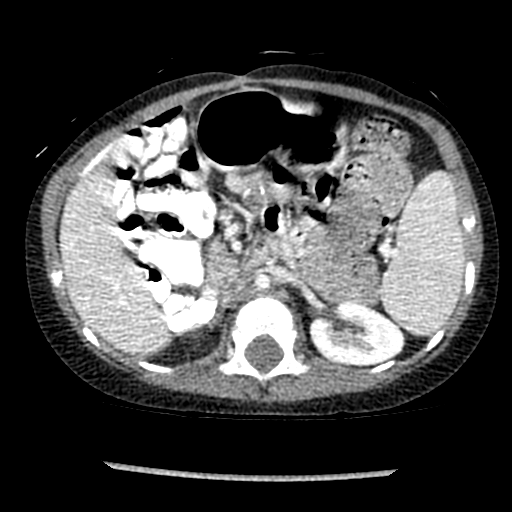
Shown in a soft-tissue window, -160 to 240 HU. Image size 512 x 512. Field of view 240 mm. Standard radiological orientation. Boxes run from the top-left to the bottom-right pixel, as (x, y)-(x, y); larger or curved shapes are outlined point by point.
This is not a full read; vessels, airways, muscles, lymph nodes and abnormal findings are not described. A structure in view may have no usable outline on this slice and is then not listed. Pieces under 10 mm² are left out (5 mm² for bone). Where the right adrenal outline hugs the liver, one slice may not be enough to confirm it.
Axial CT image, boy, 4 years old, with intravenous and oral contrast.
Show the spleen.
Outline (437, 170) (447, 172) (451, 179) (464, 269) (452, 314) (436, 331) (424, 336) (405, 329) (393, 319) (382, 301) (382, 286) (386, 271) (396, 255) (404, 208) (418, 185).
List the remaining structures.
Liver: outline (96, 164) (105, 168) (113, 178) (110, 209) (115, 238) (145, 281) (169, 333) (167, 343) (149, 354) (130, 354) (111, 345) (79, 318) (70, 298) (60, 252) (60, 221) (73, 186)
Small bowel: outline (184, 103) (188, 109) (194, 145) (203, 161) (211, 167) (207, 189) (215, 202) (216, 216) (213, 231) (201, 241) (202, 283) (199, 286) (176, 285) (174, 288) (196, 296) (203, 288) (209, 287) (206, 282) (227, 288) (238, 276) (248, 275) (226, 296) (217, 298) (217, 308) (208, 320) (176, 335) (171, 331) (144, 274) (124, 251) (117, 237) (112, 215) (114, 175) (98, 161) (84, 173) (82, 171) (122, 134); outline (269, 159) (283, 159) (309, 172) (340, 173) (326, 220) (311, 232) (295, 269) (267, 263) (270, 247) (257, 235) (260, 221) (257, 215) (237, 194) (224, 187) (225, 172) (249, 170)
Stomach: outline (244, 88) (265, 89) (331, 108) (346, 128) (345, 156) (339, 167) (317, 171) (273, 155) (242, 169) (225, 169) (210, 163) (196, 141) (196, 114) (212, 98)
Duodenum: outline (214, 238) (220, 238) (222, 240) (232, 255) (235, 265) (238, 267) (244, 263) (248, 252) (259, 240) (263, 241) (267, 245) (267, 256) (260, 264) (237, 274) (225, 286) (222, 286) (212, 282) (208, 274) (208, 249) (210, 242)
Vertebral canal: (246, 338)-(280, 369)
Large bowel: outline (375, 112) (395, 118) (409, 127) (411, 152) (406, 160) (415, 183) (397, 216) (377, 234) (369, 249) (379, 274) (378, 301) (370, 305) (348, 299) (331, 305) (301, 281) (299, 266) (312, 235) (328, 222) (340, 188) (352, 131) (362, 118)
Left kidney: outline (341, 303) (366, 306) (390, 320) (403, 335) (402, 349) (392, 357) (368, 365) (344, 363) (321, 353) (311, 335) (311, 325) (316, 319) (325, 319) (336, 328) (343, 330) (355, 327) (336, 312) (336, 306)
Bone: (51, 271)-(62, 285); (83, 327)-(98, 345); (139, 362)-(170, 372); outline (260, 297) (277, 300) (290, 313) (292, 329) (296, 333) (292, 352) (294, 358) (306, 366) (304, 371) (297, 374) (282, 373) (260, 379) (243, 373) (228, 374) (220, 369) (220, 366) (226, 364) (233, 357) (235, 342) (232, 332) (237, 327) (236, 320) (240, 310) (249, 302) with a hole (262, 333) (271, 335) (284, 352) (282, 360) (263, 376) (244, 357) (244, 349) (247, 344); (372, 361)-(393, 372); (427, 330)-(443, 349); (463, 216)-(475, 230); (465, 262)-(474, 293)
Body surface (skin): outline (281, 62) (309, 63) (375, 78) (430, 104) (457, 130) (481, 173) (497, 229) (497, 294) (483, 335) (464, 363) (439, 386) (413, 401) (374, 413) (276, 416) (171, 411) (129, 403) (95, 389) (76, 375) (54, 351) (40, 328) (30, 300) (25, 261) (26, 222) (40, 182) (57, 157) (88, 125) (157, 83) (202, 72) (239, 74)